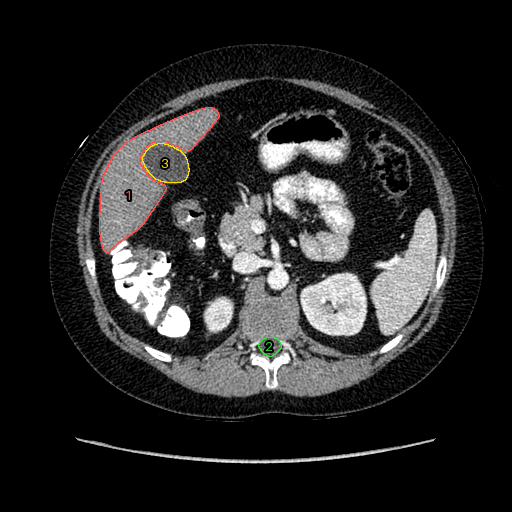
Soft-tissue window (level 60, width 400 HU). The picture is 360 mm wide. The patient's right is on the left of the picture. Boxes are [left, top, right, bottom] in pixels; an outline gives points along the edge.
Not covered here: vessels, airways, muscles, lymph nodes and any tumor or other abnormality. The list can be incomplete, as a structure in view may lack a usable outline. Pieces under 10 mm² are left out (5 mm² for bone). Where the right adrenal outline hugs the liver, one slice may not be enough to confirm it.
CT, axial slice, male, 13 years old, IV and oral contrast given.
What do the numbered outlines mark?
1: liver
2: vertebral canal
3: gallbladder
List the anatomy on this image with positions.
Liver at outline 205,107 216,109 219,116 190,150 184,151 165,141 155,141 142,152 139,159 142,167 166,189 144,223 106,253 99,234 100,193 102,178 112,156 135,136. Large bowel: outline 123,242 163,248 171,254 172,267 168,276 171,290 175,301 190,321 184,336 172,337 159,333 115,290 115,278 111,272 111,252; [171, 197, 207, 256]; outline 373,125 381,127 386,136 404,148 409,155 412,177 411,185 399,204 389,198 370,169 373,154 366,145 365,132. Gallbladder: [142, 143, 189, 182]. The right kidney is at [204, 296, 234, 333]. Duodenum at outline 220,233 233,243 236,249 233,256 228,256 220,246 218,242 218,235. The pancreas is at outline 253,194 261,194 263,207 257,215 250,219 249,229 267,240 266,244 255,252 239,249 236,243 219,228 223,215 226,213 233,215 234,209 237,205 246,206 250,201 251,195. The vertebral canal is at [258, 337, 281, 356]. The stomach is at outline 307,109 326,112 344,127 350,144 347,155 336,163 328,164 299,153 282,169 275,172 267,171 258,156 261,136 278,120. Small bowel: outline 302,170 334,181 343,191 347,204 356,218 349,251 340,261 309,260 302,253 296,240 296,234 300,230 314,234 328,226 316,205 303,199 299,200 299,216 294,219 277,208 272,201 273,182 282,176. Left kidney at outline 339,272 356,275 366,295 365,321 360,331 352,336 330,336 312,327 299,302 299,294 303,287. Spleen: outline 427,207 433,212 436,224 436,257 431,284 422,303 410,319 395,333 383,335 378,328 375,306 370,299 370,286 377,275 403,258 409,247 416,220. The bone is at [86, 260, 94, 274]; [146, 347, 170, 361]; outline 253,354 265,358 270,363 275,358 281,355 288,355 288,361 286,363 283,363 277,369 275,374 277,384 274,387 267,386 265,371 260,366 252,363 251,356; [381, 335, 401, 351]; [436, 258, 445, 287]. The body surface (skin) is at outline 238,44 309,46 342,54 377,70 423,109 454,147 471,176 479,199 483,230 483,267 473,310 456,342 438,365 416,385 386,403 339,417 272,413 236,421 200,419 166,411 131,397 102,377 80,353 60,319 50,285 50,232 60,186 81,146 112,110 150,75 193,54.